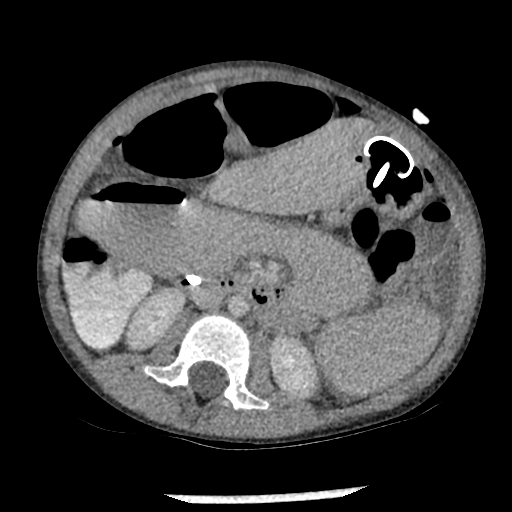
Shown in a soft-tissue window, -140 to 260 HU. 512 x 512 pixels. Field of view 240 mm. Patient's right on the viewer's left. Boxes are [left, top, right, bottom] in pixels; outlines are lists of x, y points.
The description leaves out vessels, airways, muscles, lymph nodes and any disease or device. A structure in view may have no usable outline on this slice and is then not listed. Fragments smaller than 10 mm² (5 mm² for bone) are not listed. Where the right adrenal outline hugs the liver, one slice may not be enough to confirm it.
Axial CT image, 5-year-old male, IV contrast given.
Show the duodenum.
Outline 190,274 237,280 267,288 273,292 277,300 277,312 275,317 269,323 261,323 251,303 238,293 219,292 199,288 185,290 175,283 179,278.
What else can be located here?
Liver: outline 345,117 370,120 383,131 370,135 363,142 361,150 353,156 353,160 362,167 359,181 330,205 305,213 273,214 221,203 208,195 211,182 235,162 292,144
Stomach: outline 375,135 386,135 395,139 415,160 425,186 420,204 406,217 393,216 371,205 362,205 342,224 328,226 322,220 321,213 359,185 364,174 363,147 365,142
Pancreas: [228, 270, 260, 283]
Small intestine: outline 279,284 286,284 288,286 288,299 295,307 311,315 319,321 319,325 316,328 305,332 291,333 276,329 271,326 280,311 280,302 272,287; outline 422,166 431,171 439,185 455,222 460,248 459,294 455,313 443,336 440,318 432,309 409,303 390,304 382,298 372,285 366,255 353,245 348,233 351,217 362,207 396,219 413,215 426,194
Large intestine: outline 250,80 290,81 319,88 333,98 335,115 315,131 288,143 237,153 210,177 179,180 175,184 204,202 322,230 358,251 369,271 370,294 352,315 393,306 412,306 427,310 438,318 440,338 429,357 414,371 376,393 363,396 346,394 335,389 326,379 315,355 316,340 325,321 291,301 292,266 277,257 245,254 222,274 188,272 171,278 155,274 150,289 131,313 121,338 109,348 89,346 74,328 63,288 62,247 72,228 80,197 132,173 110,147 114,136 130,123 166,104
Right kidney: outline 169,287 177,288 183,293 185,302 181,310 165,332 153,344 141,350 130,349 126,345 125,335 135,311 151,294
Left kidney: [270, 336, 317, 397]
Skeleton: outline 214,315 234,322 245,334 249,354 244,385 251,394 267,402 268,406 265,409 235,409 224,395 229,385 228,373 222,365 212,360 194,362 187,369 188,381 185,385 171,386 145,372 147,366 163,368 172,364 179,355 182,342 190,328 202,318
Outer skin contour: outline 240,60 297,68 403,112 417,126 427,129 431,139 450,158 469,188 485,244 485,280 477,320 463,354 446,380 426,401 403,415 347,433 278,445 180,437 133,419 96,394 65,360 48,329 38,293 39,237 52,192 76,148 110,110 147,84 195,66